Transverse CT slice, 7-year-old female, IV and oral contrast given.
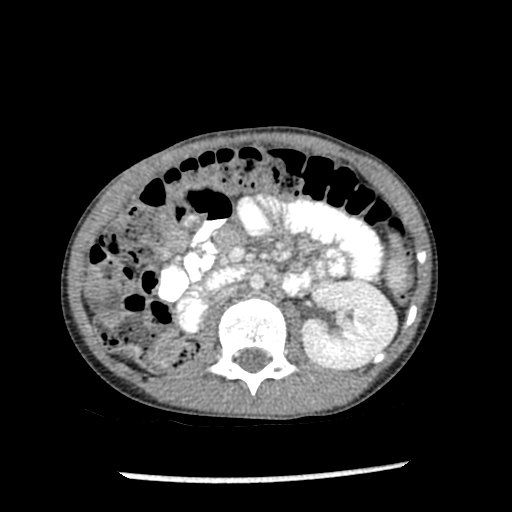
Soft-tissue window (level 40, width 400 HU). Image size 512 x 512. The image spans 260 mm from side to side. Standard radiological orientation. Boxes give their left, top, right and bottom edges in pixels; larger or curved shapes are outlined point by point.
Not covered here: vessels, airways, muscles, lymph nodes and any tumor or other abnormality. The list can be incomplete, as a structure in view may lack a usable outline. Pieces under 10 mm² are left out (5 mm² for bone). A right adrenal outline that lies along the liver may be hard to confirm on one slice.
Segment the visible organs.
- Spinal canal: outline (249, 348) (256, 348) (265, 352) (269, 356) (269, 360) (263, 368) (251, 371) (243, 368) (238, 363) (238, 354)
- Spleen: outline (392, 234) (395, 234) (400, 240) (406, 258) (407, 278) (405, 285) (400, 289) (391, 287) (386, 281) (390, 254) (389, 237); 2.3 cm²
- Duodenum: outline (249, 262) (260, 262) (273, 266) (279, 273) (281, 281) (277, 283) (255, 271) (234, 283) (216, 289) (207, 300) (199, 330) (194, 334) (184, 333) (175, 319) (174, 307) (188, 289) (191, 286) (201, 284) (205, 276) (215, 270); 6.4 cm²
- Small intestine: outline (185, 187) (213, 188) (231, 198) (272, 195) (291, 203) (302, 198) (356, 218) (372, 229) (385, 245) (387, 262) (383, 276) (379, 283) (342, 277) (325, 283) (300, 299) (289, 297) (282, 289) (282, 279) (287, 272) (301, 272) (306, 265) (306, 256) (298, 246) (272, 238) (232, 246) (217, 257) (199, 283) (190, 284) (173, 303) (149, 296) (139, 288) (138, 279) (152, 248) (165, 242) (172, 202) (178, 191); 41.8 cm²
- Large intestine: outline (242, 143) (285, 145) (327, 154) (346, 162) (372, 183) (396, 209) (411, 240) (415, 282) (408, 303) (401, 307) (390, 293) (403, 290) (409, 280) (408, 256) (401, 237) (395, 231) (389, 233) (382, 226) (371, 227) (354, 215) (304, 197) (284, 200) (272, 193) (232, 196) (215, 187) (183, 186) (171, 200) (163, 242) (149, 250) (137, 276) (137, 288) (150, 298) (170, 304) (179, 331) (184, 336) (198, 338) (202, 349) (188, 368) (172, 375) (154, 373) (106, 353) (94, 331) (92, 311) (84, 298) (85, 263) (93, 241) (114, 214) (170, 164) (211, 147); 61.8 cm²
- Left kidney: outline (343, 279) (365, 281) (378, 289) (395, 312) (397, 331) (392, 340) (366, 364) (349, 370) (334, 370) (317, 365) (308, 357) (302, 344) (302, 326) (307, 318) (314, 315) (327, 324) (331, 333) (341, 332) (350, 325) (353, 317) (349, 311) (322, 309) (313, 299) (314, 292) (319, 288); 15.8 cm²
- Bones: outline (252, 298) (265, 300) (280, 311) (285, 326) (283, 355) (295, 368) (278, 379) (272, 377) (263, 379) (253, 394) (242, 379) (230, 379) (210, 369) (222, 356) (219, 336) (222, 316) (231, 306) with a hole (246, 346) (267, 350) (273, 360) (257, 373) (243, 370) (231, 361) (231, 356); left=376, top=354, right=381, bottom=361; left=407, top=306, right=416, bottom=324; left=418, top=253, right=425, bottom=261
- Skin surface: outline (265, 126) (304, 128) (339, 139) (379, 158) (407, 184) (427, 216) (437, 253) (437, 293) (427, 328) (411, 356) (388, 382) (361, 403) (331, 415) (287, 420) (224, 419) (172, 413) (135, 401) (109, 385) (91, 368) (66, 326) (61, 303) (61, 275) (74, 228) (101, 189) (141, 160) (203, 134)